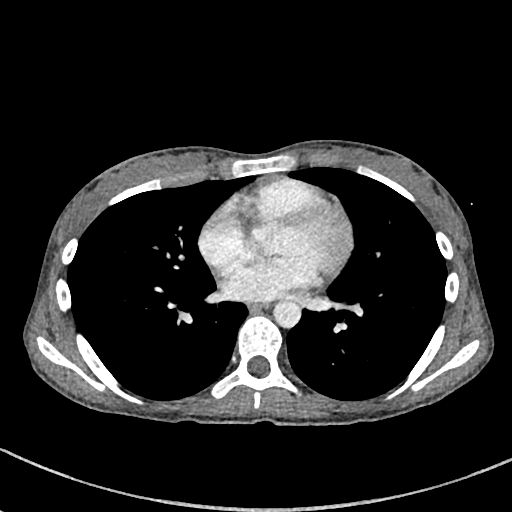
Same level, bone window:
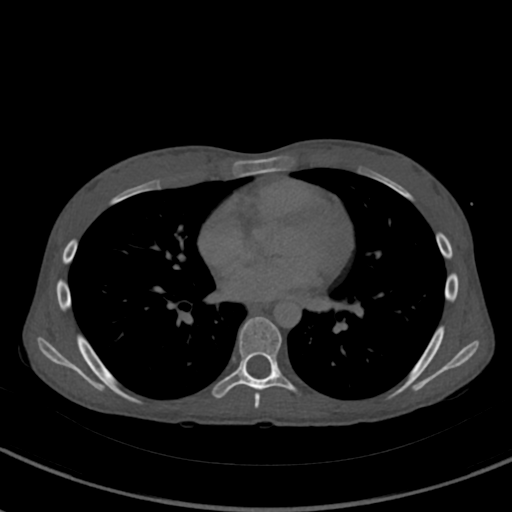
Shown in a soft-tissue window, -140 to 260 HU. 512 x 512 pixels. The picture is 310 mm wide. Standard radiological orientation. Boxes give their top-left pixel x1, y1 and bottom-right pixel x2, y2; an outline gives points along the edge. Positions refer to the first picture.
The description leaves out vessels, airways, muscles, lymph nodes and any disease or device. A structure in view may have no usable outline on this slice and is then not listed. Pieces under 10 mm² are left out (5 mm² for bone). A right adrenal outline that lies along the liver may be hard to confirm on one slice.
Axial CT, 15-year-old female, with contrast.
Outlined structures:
| Structure | Location |
|---|---|
| Spinal canal | x1=248 y1=357 x2=269 y2=377 |
| Right lung | outline [237, 178, 248, 181, 234, 189, 205, 218, 195, 242, 215, 283, 215, 288, 202, 300, 206, 304, 214, 304, 216, 309, 221, 302, 236, 302, 247, 311, 237, 328, 229, 360, 208, 385, 190, 395, 153, 399, 135, 393, 112, 374, 74, 318, 68, 271, 78, 243, 105, 210, 131, 196] with a hole [180, 224, 184, 227, 178, 233, 184, 239, 182, 250, 174, 236] with a hole [178, 253, 186, 256, 183, 262, 175, 257] with a hole [155, 285, 164, 292, 153, 292, 151, 289] with a hole [168, 300, 178, 301, 178, 307, 188, 311, 194, 322, 177, 326, 177, 313, 165, 306]; about 95.7 cm² on this slice |
| Left lung | outline [308, 168, 348, 170, 376, 180, 408, 200, 433, 231, 445, 263, 443, 311, 435, 330, 409, 372, 391, 388, 373, 397, 337, 399, 325, 395, 297, 375, 288, 357, 286, 338, 301, 319, 303, 310, 318, 313, 346, 310, 359, 318, 364, 315, 364, 308, 358, 301, 337, 301, 328, 294, 328, 289, 350, 264, 356, 247, 354, 226, 336, 194, 292, 176, 292, 173] with a hole [344, 318, 348, 328, 335, 334, 332, 327]; about 82.3 cm² on this slice |
| Heart | outline [274, 173, 323, 190, 338, 201, 351, 229, 350, 253, 335, 278, 318, 295, 269, 301, 227, 296, 220, 290, 202, 253, 200, 235, 211, 216, 232, 195, 260, 176]; about 54.6 cm² on this slice |
| Esophagus | x1=249 y1=303 x2=264 y2=315 |
| Right breast | outline [188, 151, 203, 152, 206, 155, 205, 161, 190, 169, 139, 181, 119, 189, 91, 211, 63, 241, 58, 244, 54, 242, 58, 224, 66, 207, 93, 180, 132, 160]; about 13.5 cm² on this slice |
| Left breast | outline [354, 147, 397, 156, 423, 171, 454, 205, 465, 229, 468, 246, 464, 248, 458, 244, 433, 214, 401, 183, 372, 168, 351, 162, 341, 155, 346, 149]; about 11.9 cm² on this slice |
| Skeleton | outline [78, 335, 80, 335, 91, 347, 115, 380, 116, 386, 125, 394, 139, 400, 141, 403, 130, 401, 117, 394, 107, 386, 100, 391, 73, 369, 50, 360, 42, 353, 38, 346, 37, 338, 41, 337, 51, 344, 66, 359, 77, 366, 88, 377, 102, 384, 103, 382, 91, 370, 78, 349, 76, 341]; x1=56 y1=279 x2=70 y2=310; x1=62 y1=239 x2=77 y2=263; outline [152, 180, 159, 180, 159, 188, 152, 188, 140, 191, 119, 201, 110, 203, 112, 198, 123, 191, 150, 182]; outline [256, 316, 268, 319, 277, 328, 281, 336, 281, 343, 275, 358, 277, 366, 281, 374, 294, 386, 296, 391, 280, 386, 270, 386, 260, 390, 238, 384, 223, 396, 217, 398, 212, 394, 215, 385, 235, 371, 240, 364, 242, 358, 239, 352, 240, 331, 250, 318] with a hole [258, 354, 266, 357, 270, 363, 270, 373, 264, 378, 255, 378, 246, 369, 247, 361]; x1=233 y1=156 x2=291 y2=176; x1=254 y1=392 x2=260 y2=408; outline [360, 166, 363, 166, 376, 172, 400, 185, 413, 197, 413, 200, 404, 196, 385, 183, 369, 175, 360, 173, 358, 171]; outline [440, 326, 444, 327, 443, 338, 438, 350, 431, 361, 405, 389, 389, 398, 388, 397, 391, 394, 400, 388, 407, 381, 411, 371, 424, 353, 435, 332]; outline [475, 340, 479, 342, 477, 349, 466, 361, 456, 367, 443, 371, 418, 390, 415, 391, 412, 389, 412, 386, 414, 384, 436, 372, 463, 347]; x1=436 y1=232 x2=452 y2=258; x1=445 y1=273 x2=458 y2=301 |
| Outer skin contour | outline [324, 139, 362, 142, 393, 150, 426, 170, 459, 206, 471, 235, 477, 276, 493, 333, 491, 356, 474, 377, 434, 403, 385, 419, 344, 425, 219, 425, 158, 421, 98, 411, 71, 400, 38, 375, 24, 348, 24, 325, 52, 229, 67, 204, 92, 179, 123, 160, 166, 148, 209, 146, 257, 154, 297, 142] |